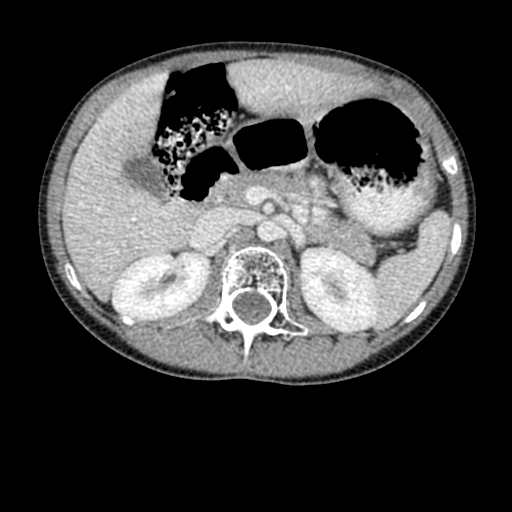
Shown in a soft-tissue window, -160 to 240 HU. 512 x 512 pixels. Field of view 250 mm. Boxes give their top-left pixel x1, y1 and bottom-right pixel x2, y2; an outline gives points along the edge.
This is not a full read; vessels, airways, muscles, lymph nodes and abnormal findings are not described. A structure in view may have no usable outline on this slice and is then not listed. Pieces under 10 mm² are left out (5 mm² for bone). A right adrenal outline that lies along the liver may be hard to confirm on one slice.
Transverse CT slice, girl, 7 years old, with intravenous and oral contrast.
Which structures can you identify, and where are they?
[{"structure": "spinal canal", "location": ["outline [244, 293, 259, 294, 267, 300, 268, 312, 261, 320, 254, 323, 248, 323, 243, 321, 237, 315, 234, 308, 234, 302, 237, 297]"]},
{"structure": "liver", "location": ["outline [166, 72, 171, 74, 162, 95, 153, 147, 149, 153, 124, 157, 120, 170, 130, 184, 142, 188, 156, 201, 170, 203, 184, 199, 197, 205, 199, 210, 182, 249, 155, 249, 130, 259, 117, 272, 107, 301, 101, 300, 80, 276, 64, 240, 62, 212, 68, 171, 80, 143, 105, 108, 128, 88]", "outline [248, 57, 271, 57, 329, 70, 371, 82, 378, 88, 359, 97, 314, 109, 277, 114, 253, 113, 238, 100, 223, 67, 228, 60]"]},
{"structure": "gallbladder", "location": ["outline [126, 160, 149, 160, 156, 167, 161, 177, 166, 183, 168, 187, 167, 192, 164, 194, 158, 192, 149, 192, 137, 182, 131, 179, 127, 175, 124, 168]"]},
{"structure": "spleen", "location": ["outline [438, 210, 444, 211, 450, 220, 449, 236, 441, 262, 431, 281, 403, 316, 380, 330, 375, 325, 380, 311, 376, 283, 378, 268, 384, 260, 411, 251, 417, 244, 421, 222, 427, 215]"]},
{"structure": "stomach", "location": ["outline [370, 97, 403, 110, 422, 130, 435, 155, 435, 198, 416, 221, 398, 233, 378, 235, 354, 220, 342, 207, 324, 166, 316, 159, 251, 170, 242, 166, 234, 156, 230, 133, 245, 124, 265, 117, 302, 117, 343, 102]"]},
{"structure": "pancreas", "location": ["outline [272, 171, 300, 174, 319, 182, 337, 218, 352, 222, 368, 233, 373, 244, 374, 262, 364, 265, 334, 243, 312, 244, 306, 226, 293, 207, 276, 190, 267, 186, 250, 187, 233, 205, 214, 205, 205, 200, 214, 185, 224, 176]"]},
{"structure": "duodenum", "location": ["outline [213, 146, 220, 146, 225, 149, 236, 162, 239, 170, 218, 176, 203, 198, 199, 200, 183, 197, 180, 193, 180, 187, 182, 173, 186, 165, 197, 152]"]},
{"structure": "large intestine", "location": ["outline [215, 62, 223, 63, 225, 77, 235, 99, 251, 115, 237, 123, 221, 142, 195, 151, 179, 173, 179, 187, 173, 189, 155, 156, 166, 91, 171, 79, 178, 73]"]},
{"structure": "right kidney", "location": ["outline [159, 251, 202, 255, 209, 262, 205, 284, 192, 301, 171, 315, 154, 320, 126, 317, 116, 309, 112, 300, 118, 278, 135, 259]"]},
{"structure": "left kidney", "location": ["outline [313, 246, 336, 249, 371, 275, 378, 308, 368, 327, 357, 332, 342, 331, 326, 323, 310, 309, 302, 290, 298, 257, 303, 250]"]},
{"structure": "skeleton", "location": ["x1=66 y1=265 x2=80 y2=288", "outline [248, 247, 267, 249, 280, 259, 286, 276, 287, 317, 302, 324, 304, 330, 297, 334, 287, 332, 273, 335, 264, 330, 256, 331, 246, 351, 244, 333, 240, 328, 226, 330, 218, 322, 201, 323, 198, 319, 202, 314, 213, 313, 219, 306, 224, 277, 222, 273, 234, 253] with a hole [250, 290, 259, 291, 271, 304, 270, 314, 255, 325, 244, 323, 235, 314, 231, 304, 238, 293]", "x1=405 y1=302 x2=425 y2=321", "x1=443 y1=157 x2=457 y2=173", "x1=451 y1=224 x2=461 y2=253"]},
{"structure": "outer skin contour", "location": ["outline [226, 41, 323, 46, 381, 62, 407, 75, 429, 94, 461, 144, 471, 173, 476, 203, 475, 237, 465, 277, 451, 305, 431, 331, 406, 353, 379, 369, 351, 379, 314, 385, 247, 379, 188, 379, 168, 375, 120, 355, 94, 337, 70, 313, 50, 280, 40, 246, 38, 198, 48, 154, 71, 110, 99, 81, 132, 62, 183, 46]"]}]